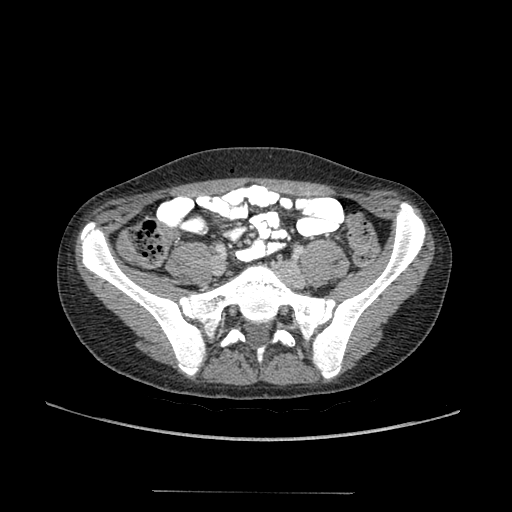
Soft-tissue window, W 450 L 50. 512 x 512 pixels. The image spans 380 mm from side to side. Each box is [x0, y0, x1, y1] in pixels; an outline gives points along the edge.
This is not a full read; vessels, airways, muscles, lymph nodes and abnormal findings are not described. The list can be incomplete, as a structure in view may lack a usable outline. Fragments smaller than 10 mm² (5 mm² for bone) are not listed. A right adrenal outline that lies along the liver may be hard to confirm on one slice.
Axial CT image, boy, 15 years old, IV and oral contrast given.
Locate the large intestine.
Outline 148,215 154,217 168,249 166,260 156,269 135,267 126,263 118,255 115,246 115,237 118,229 122,227 132,227; outline 353,210 359,210 367,216 375,229 379,242 379,255 374,261 364,266 357,266 352,262 351,257 353,250 346,237 348,224 345,216.
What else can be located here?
Small intestine: outline 250,184 264,186 291,199 333,198 343,209 343,223 338,231 300,237 271,255 239,264 229,253 253,243 259,235 258,230 250,224 244,234 231,243 222,233 243,222 227,220 201,208 199,212 207,223 207,232 196,234 180,230 168,244 156,216 156,210 163,201 186,195 219,195
Bones: outline 92,222 93,228 103,234 120,270 146,291 176,303 182,317 199,331 204,349 201,361 193,374 186,373 178,365 180,362 157,320 142,305 83,263 81,233; outline 403,203 412,208 423,224 422,244 407,266 360,314 348,338 339,371 331,377 325,377 314,360 314,342 331,323 333,315 319,323 307,339 289,304 280,305 272,317 260,323 243,317 238,304 228,304 222,309 211,335 205,327 209,318 203,322 183,312 180,298 211,291 250,267 263,266 294,293 333,300 333,314 344,300 369,287 385,269 393,249 396,218; outline 233,329 238,330 243,335 244,341 242,341 239,338 234,342 230,342 223,346 221,345 221,342; [258, 347, 263, 360]; outline 278,330 285,330 288,332 294,339 294,343 292,345 288,345 279,339 273,341 274,335
Skin surface: outline 218,148 285,148 306,152 401,184 428,204 449,240 451,268 439,314 426,337 410,355 378,377 346,391 291,399 240,400 196,397 156,389 113,371 85,347 64,313 56,281 58,251 72,217 100,192 178,158